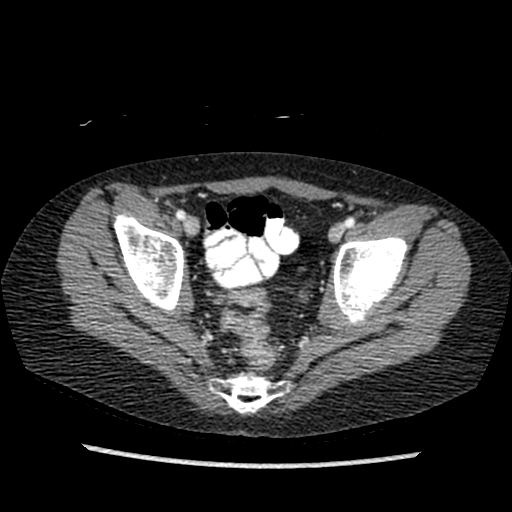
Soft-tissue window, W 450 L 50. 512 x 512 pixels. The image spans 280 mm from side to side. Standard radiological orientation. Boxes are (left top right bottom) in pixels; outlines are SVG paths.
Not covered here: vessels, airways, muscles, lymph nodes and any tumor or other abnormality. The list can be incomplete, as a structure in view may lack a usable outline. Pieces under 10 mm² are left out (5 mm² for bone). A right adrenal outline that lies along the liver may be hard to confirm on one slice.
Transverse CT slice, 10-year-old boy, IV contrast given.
Anatomy:
- Small intestine: outline M248 194H263L278 204L284 210L285 221L299 235V245L279 258L277 270L269 279L225 289L215 281L206 266L202 242L204 206L209 200L224 204L231 198Z; 20.9 cm²
- Rectum: outline M223 308H230L244 315L254 314L268 324L270 328L268 341L278 353L277 362L272 367L264 370H252L246 366L241 352L242 343L240 339L232 333L220 329V316Z; 6.5 cm²
- Large intestine: (226 287 269 315); 2.6 cm²
- Bones: outline M119 215L132 217L148 229L173 238L180 245L184 260L183 274L178 298L171 310L153 304L142 294L129 274L114 227Z; outline M240 377H246L248 379H251L253 377L262 378L270 383L265 389V392L269 396L281 392L283 394L272 398L254 411L240 412L232 407L220 394L215 392H220L230 396L232 394L231 387L233 384L226 380Z with a hole M237 393H257L260 397L254 402H243L238 401L235 398V395Z; outline M388 237L399 238L406 245L400 270L392 286L388 288L387 294L364 310L363 319L351 323L343 316L334 290V267L340 249L351 241Z
- Skin surface: outline M238 151L302 154L381 170L445 198L491 233L510 255V299L489 359L471 390L422 415L338 433L295 438L239 437L186 431L145 421L48 381L27 367L1 298V268L33 216L65 188L104 170L172 156Z